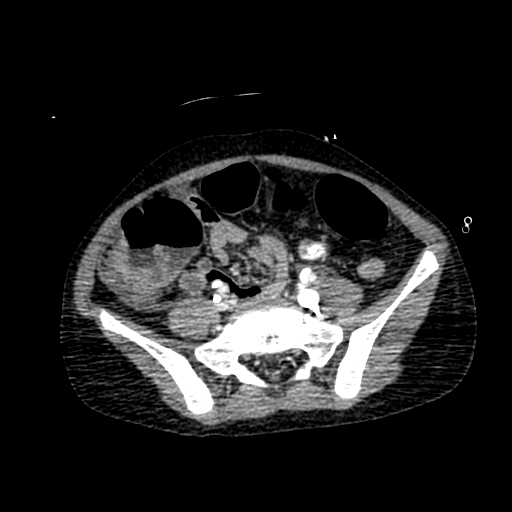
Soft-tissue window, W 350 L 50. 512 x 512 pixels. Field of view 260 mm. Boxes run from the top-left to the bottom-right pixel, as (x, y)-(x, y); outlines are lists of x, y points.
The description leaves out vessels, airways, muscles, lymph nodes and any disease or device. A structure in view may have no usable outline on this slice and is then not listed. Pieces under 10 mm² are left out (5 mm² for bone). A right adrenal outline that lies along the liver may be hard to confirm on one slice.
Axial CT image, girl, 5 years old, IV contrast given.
Outlined structures:
- Large bowel: outline (246, 158) (305, 174) (340, 172) (353, 176) (389, 207) (393, 217) (391, 228) (375, 243) (360, 246) (301, 213) (281, 208) (253, 209) (213, 223) (191, 260) (175, 279) (171, 291) (156, 304) (134, 305) (107, 287) (97, 271) (98, 252) (114, 222) (128, 206) (152, 192) (188, 184) (206, 172); (357, 255)-(384, 280); area 50.9 cm²
- Small bowel: outline (233, 218) (276, 236) (314, 240) (330, 248) (321, 260) (292, 258) (287, 284) (267, 301) (245, 303) (215, 292) (194, 294) (183, 291) (180, 281) (206, 254) (211, 231); area 18.9 cm²
- Bone: outline (103, 311) (141, 336) (165, 348) (169, 348) (184, 357) (208, 389) (213, 401) (211, 408) (204, 413) (197, 414) (190, 410) (184, 395) (171, 374) (155, 357) (132, 339) (121, 333) (106, 329) (103, 326) (100, 317); outline (274, 307) (293, 308) (341, 328) (342, 338) (333, 353) (323, 365) (310, 365) (306, 378) (298, 379) (296, 375) (298, 370) (305, 369) (310, 363) (310, 356) (304, 349) (297, 347) (274, 352) (250, 351) (237, 357) (240, 365) (263, 382) (261, 386) (241, 381) (232, 373) (219, 373) (196, 357) (196, 348) (217, 338) (224, 327) (233, 324) (238, 316) (250, 311) (268, 311); outline (426, 251) (431, 252) (435, 257) (438, 264) (437, 268) (415, 286) (392, 310) (373, 341) (362, 371) (360, 388) (353, 397) (343, 398) (336, 393) (334, 387) (338, 368) (348, 349) (350, 336) (357, 329) (379, 317) (395, 301) (414, 274)
- Body surface (skin): outline (270, 128) (298, 130) (334, 142) (396, 184) (447, 227) (461, 255) (475, 300) (477, 333) (467, 372) (448, 393) (400, 413) (348, 425) (265, 435) (179, 435) (95, 411) (74, 390) (60, 345) (64, 281) (80, 241) (118, 193) (147, 164) (167, 150) (200, 136) (232, 135)